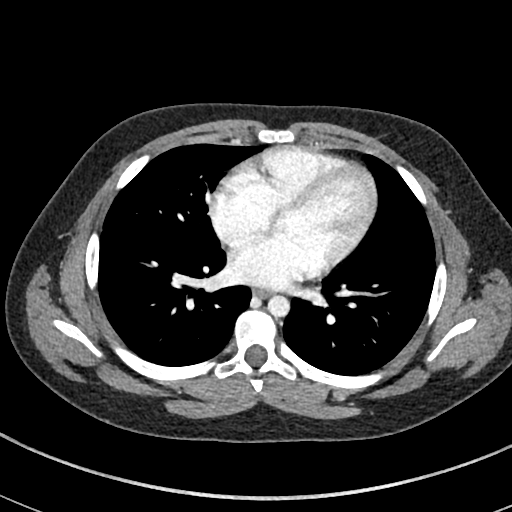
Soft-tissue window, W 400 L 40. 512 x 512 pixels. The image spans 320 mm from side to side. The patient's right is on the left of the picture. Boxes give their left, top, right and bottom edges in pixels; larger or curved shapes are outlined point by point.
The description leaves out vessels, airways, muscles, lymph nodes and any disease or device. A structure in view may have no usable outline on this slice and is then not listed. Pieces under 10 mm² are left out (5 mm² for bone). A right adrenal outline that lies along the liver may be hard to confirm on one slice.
Pediatric CT, axial slice, girl, 10 years old, contrast given.
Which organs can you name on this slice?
Right lung, heart, spinal canal, esophagus and left lung.
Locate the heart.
Outline (275, 145) (315, 146) (354, 158) (368, 169) (377, 190) (375, 213) (358, 244) (315, 283) (295, 292) (238, 281) (230, 271) (228, 257) (210, 216) (210, 197) (224, 175) (243, 160).
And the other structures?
- Right lung: outline (195, 144) (254, 146) (257, 150) (222, 171) (213, 188) (203, 181) (205, 215) (225, 254) (223, 266) (210, 273) (210, 267) (203, 265) (202, 277) (173, 271) (169, 285) (177, 290) (185, 287) (206, 294) (244, 286) (251, 296) (247, 306) (235, 318) (227, 342) (212, 357) (188, 365) (163, 365) (145, 359) (132, 349) (104, 310) (98, 288) (100, 237) (106, 215) (123, 188) (157, 156) (174, 148) with a hole (177, 211) (184, 217) (184, 222) (175, 215) with a hole (151, 259) (160, 265) (148, 268) (138, 263) with a hole (186, 293) (194, 298) (196, 304) (191, 312) (185, 309)
- Spinal canal: left=245, top=344, right=266, bottom=365
- Esophagus: left=252, top=288, right=276, bottom=299
- Left lung: outline (366, 156) (372, 156) (392, 168) (421, 205) (433, 239) (435, 272) (425, 312) (407, 342) (382, 365) (364, 373) (345, 375) (321, 369) (293, 351) (284, 338) (284, 323) (296, 299) (327, 309) (325, 322) (329, 326) (336, 322) (328, 296) (323, 291) (323, 282) (348, 263) (352, 264) (362, 252) (362, 243) (380, 207) (378, 186) with a hole (343, 281) (349, 289) (393, 291) (378, 298) (334, 298) (331, 292) with a hole (348, 301) (355, 301) (358, 307) (355, 310) (347, 308) (344, 304)
- Bones: outline (55, 320) (59, 320) (75, 326) (101, 354) (99, 356) (96, 355) (84, 343) (74, 337) (65, 334) (55, 325); left=85, top=234, right=98, bottom=287; outline (117, 348) (124, 350) (146, 362) (164, 367) (183, 367) (212, 362) (213, 365) (204, 373) (193, 377) (175, 380) (160, 380) (144, 375) (128, 365) (117, 353); outline (144, 156) (148, 157) (145, 164) (128, 182) (123, 186) (118, 187) (117, 184) (124, 171) (134, 161); outline (253, 310) (263, 312) (271, 318) (275, 328) (273, 351) (279, 359) (293, 369) (295, 373) (294, 379) (290, 379) (272, 369) (261, 372) (260, 368) (266, 362) (268, 356) (267, 350) (258, 343) (253, 343) (244, 352) (244, 361) (251, 368) (249, 373) (236, 371) (221, 378) (216, 375) (215, 370) (218, 364) (229, 361) (238, 352) (236, 323) (239, 317) (245, 312); left=250, top=380, right=262, bottom=391; left=259, top=130, right=293, bottom=141; outline (282, 344) (284, 344) (300, 359) (324, 372) (349, 377) (378, 375) (379, 378) (373, 383) (359, 388) (343, 388) (318, 382) (306, 377) (291, 361) (282, 355); outline (398, 167) (403, 168) (410, 173) (419, 184) (425, 197) (424, 203) (416, 196) (410, 188) (400, 174); outline (440, 265) (443, 265) (445, 269) (446, 287) (441, 305) (435, 317) (429, 323) (429, 304) (436, 273); outline (470, 318) (475, 319) (475, 323) (468, 330) (451, 337) (443, 345) (439, 352) (431, 360) (429, 360) (428, 357) (437, 347) (444, 336) (455, 325)
- Skin surface: outline (207, 102) (363, 108) (403, 116) (439, 133) (456, 150) (511, 225) (510, 368) (462, 402) (420, 425) (384, 437) (351, 441) (230, 443) (135, 433) (92, 417) (42, 382) (14, 348) (3, 313) (10, 271) (24, 238) (80, 158) (115, 125) (147, 110)